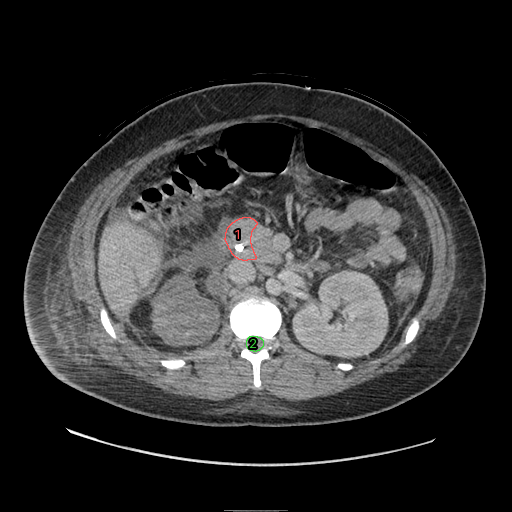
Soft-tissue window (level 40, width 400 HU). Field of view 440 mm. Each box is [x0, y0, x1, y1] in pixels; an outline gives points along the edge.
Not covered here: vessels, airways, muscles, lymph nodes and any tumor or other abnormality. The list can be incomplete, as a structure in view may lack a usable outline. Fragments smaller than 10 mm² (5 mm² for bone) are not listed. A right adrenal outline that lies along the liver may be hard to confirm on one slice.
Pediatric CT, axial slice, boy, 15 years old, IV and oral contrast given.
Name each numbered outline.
1: duodenum
2: vertebral canal
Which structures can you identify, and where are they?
[{"structure": "liver", "location": ["outline 112,220 122,220 146,229 161,252 161,262 154,277 122,318 108,306 98,276 100,238 106,224"]},
{"structure": "large bowel", "location": ["outline 260,120 314,127 334,134 390,168 397,175 397,185 389,193 370,193 298,167 278,176 247,175 231,189 192,203 167,217 143,222 131,217 131,204 153,182 171,173 172,162 180,153 224,128", "outline 414,261 419,266 422,273 422,283 420,289 414,297 400,301 395,296 393,289 396,273 403,265"]},
{"structure": "right kidney", "location": ["outline 180,273 190,275 197,292 211,301 219,311 219,326 216,332 203,343 187,348 167,344 154,331 151,321 153,298 170,278"]},
{"structure": "duodenum", "location": ["outline 242,217 250,217 257,222 257,224 251,232 250,237 251,246 256,256 255,259 238,259 231,253 224,239 227,227 232,222"]},
{"structure": "vertebral canal", "location": ["outline 249,336 260,337 263,340 263,346 256,351 248,349 246,346 246,340"]},
{"structure": "pancreas", "location": ["outline 258,226 263,226 272,232 273,245 283,258 283,262 281,264 274,264 265,260 254,247 252,242 252,235 254,229"]},
{"structure": "left kidney", "location": ["outline 343,270 361,272 373,280 381,293 388,316 387,332 380,344 368,353 353,357 309,350 298,341 292,326 294,315 308,301 317,307 328,323 340,316 321,301 318,292 327,277"]},
{"structure": "small bowel", "location": ["outline 367,196 373,196 384,207 394,208 400,214 401,223 394,233 407,249 407,255 402,261 393,261 386,265 375,261 368,263 362,269 346,261 378,240 378,233 372,225 355,223 340,232 324,226 309,231 304,228 305,218 312,209 328,207 344,212 351,201"]},
{"structure": "bone", "location": ["outline 102,310 104,310 106,313 109,322 113,328 115,337 113,337 107,332 102,323", "outline 171,360 182,360 184,363 183,365 177,368 169,368 162,364 162,361", "outline 252,298 257,300 259,303 262,301 268,301 273,304 280,313 281,322 279,328 270,339 264,338 260,335 251,335 246,338 239,338 230,326 230,314 233,308 240,302 244,302", "outline 244,349 247,349 254,354 262,349 265,349 268,353 268,357 260,362 259,386 256,386 254,384 253,367 251,362 241,356 242,350", "[338, 364, 351, 369]", "outline 414,321 417,322 417,331 413,338 406,343 406,334"]},
{"structure": "body surface (skin)", "location": ["outline 256,81 337,90 368,100 402,120 438,156 469,207 485,262 483,309 469,348 445,377 419,395 373,415 319,425 214,427 181,423 134,413 67,385 48,370 36,353 28,336 23,303 28,257 56,198 73,174 108,138 149,108 205,86"]}]